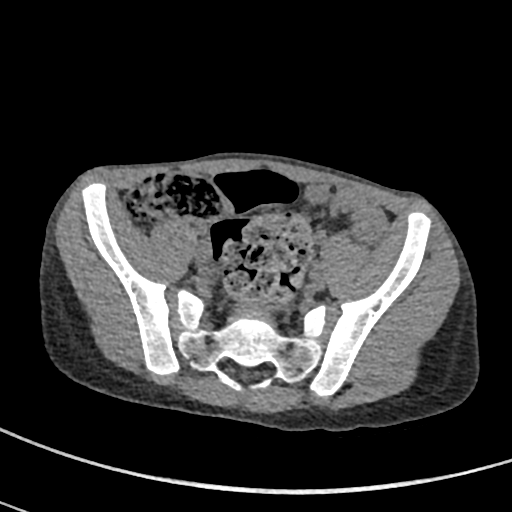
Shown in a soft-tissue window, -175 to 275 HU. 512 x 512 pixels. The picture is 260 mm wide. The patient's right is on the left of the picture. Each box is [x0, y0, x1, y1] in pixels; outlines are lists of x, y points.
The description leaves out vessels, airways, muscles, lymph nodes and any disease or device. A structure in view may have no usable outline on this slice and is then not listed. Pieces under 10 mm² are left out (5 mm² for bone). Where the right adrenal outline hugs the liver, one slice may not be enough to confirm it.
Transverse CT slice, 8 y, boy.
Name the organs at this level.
Large intestine and rectum.
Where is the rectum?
Outline 282,209 304,212 314,220 317,229 315,257 301,287 286,305 276,309 244,307 229,302 222,295 208,259 206,234 209,224 221,218; 23.3 cm².
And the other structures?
- Large intestine: outline 252,168 272,169 304,185 341,183 352,186 381,208 389,230 375,245 361,243 353,236 343,215 332,217 303,200 245,214 232,215 224,211 218,217 200,222 186,219 153,223 136,221 127,216 122,206 130,188 155,171 190,171 213,182 213,173; 27.4 cm²
- Bones: outline 94,183 105,186 104,199 109,224 128,263 142,277 165,286 163,296 168,307 167,326 171,346 178,364 176,371 159,374 146,365 140,330 130,297 100,253 89,230 82,191; outline 182,290 203,304 197,332 207,328 219,332 239,319 253,319 266,323 278,336 291,339 300,337 305,331 306,314 323,306 324,323 317,337 320,353 316,364 302,377 287,381 276,375 278,368 272,361 244,365 229,356 222,356 215,363 216,368 239,389 224,383 213,370 186,365 178,346 178,339 184,331 178,312 178,293; [252, 380, 269, 387]; outline 414,212 422,213 430,220 418,270 372,326 339,387 331,394 319,395 310,386 321,368 331,333 342,315 341,305 370,296 387,279 404,246 408,216
- Skin surface: outline 225,152 282,156 336,168 419,194 438,210 463,251 476,297 479,372 472,391 461,403 431,417 385,427 289,431 115,399 80,385 55,366 42,336 39,276 46,227 63,192 82,173 98,166 177,162